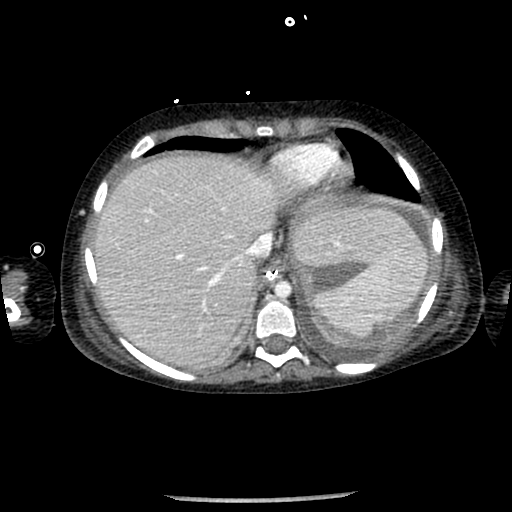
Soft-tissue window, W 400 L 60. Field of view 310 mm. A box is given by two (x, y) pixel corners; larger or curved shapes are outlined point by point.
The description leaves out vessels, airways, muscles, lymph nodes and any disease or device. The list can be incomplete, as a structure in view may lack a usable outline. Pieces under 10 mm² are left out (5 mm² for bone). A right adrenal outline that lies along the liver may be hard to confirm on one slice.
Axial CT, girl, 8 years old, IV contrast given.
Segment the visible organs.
- Liver: outline (186, 154) (222, 158) (253, 168) (272, 185) (276, 212) (272, 226) (246, 247) (247, 257) (254, 266) (254, 285) (245, 315) (230, 340) (212, 360) (172, 365) (151, 357) (122, 335) (111, 322) (99, 296) (94, 237) (108, 198) (131, 171) (151, 160); outline (356, 207) (382, 208) (400, 214) (427, 251) (427, 269) (416, 299) (405, 311) (388, 321) (386, 318) (394, 291) (394, 275) (389, 265) (371, 260) (352, 260) (310, 267) (292, 251) (293, 231) (301, 220) (322, 211); 136.3 cm²
- Right lung: (154, 136)-(243, 151); 3.6 cm²
- Esophagus: (259, 263)-(284, 286); 1.6 cm²
- Spinal canal: (266, 334)-(286, 352)
- Heart: outline (301, 143) (328, 143) (334, 146) (339, 159) (349, 167) (346, 179) (338, 185) (323, 190) (288, 191) (280, 186) (269, 174) (266, 163) (278, 150); 11.8 cm²
- Spleen: outline (373, 267) (388, 269) (391, 276) (391, 293) (381, 322) (365, 336) (354, 336) (341, 330) (315, 309) (313, 301) (317, 293) (333, 290); 13.2 cm²
- Left lung: outline (341, 128) (355, 130) (376, 141) (401, 169) (415, 190) (418, 199) (412, 201) (374, 191) (358, 182) (352, 157) (337, 133); 10.2 cm²
- Bones: (4, 298)-(20, 321); (85, 248)-(97, 283); (94, 182)-(107, 211); outline (121, 338) (152, 359) (169, 366) (175, 370) (189, 374) (193, 376) (193, 379) (177, 379) (152, 369) (134, 356) (122, 343) (120, 339); (131, 136)-(153, 158); outline (292, 346) (294, 346) (301, 355) (307, 359) (307, 363) (301, 357) (292, 357) (287, 359) (281, 365) (275, 367) (268, 361) (258, 357) (255, 354) (256, 349) (258, 347) (261, 347) (266, 353) (277, 356) (285, 353); (256, 301)-(295, 337); (257, 127)-(272, 135); (336, 363)-(374, 374); outline (399, 156) (404, 159) (414, 171) (419, 182) (419, 188) (416, 188) (407, 177) (398, 160); outline (433, 285) (436, 286) (436, 292) (433, 301) (424, 317) (420, 321) (418, 321) (418, 314) (421, 304) (429, 289); (431, 219)-(442, 252)
- Skin surface: outline (326, 99) (360, 102) (386, 112) (415, 132) (442, 162) (465, 204) (484, 272) (490, 276) (510, 272) (510, 298) (496, 331) (477, 332) (448, 353) (368, 381) (316, 391) (271, 394) (198, 393) (128, 377) (91, 360) (59, 327) (37, 341) (26, 342) (16, 337) (1, 301) (1, 256) (36, 252) (48, 265) (57, 264) (70, 211) (86, 174) (105, 147) (126, 127) (152, 112) (179, 104)